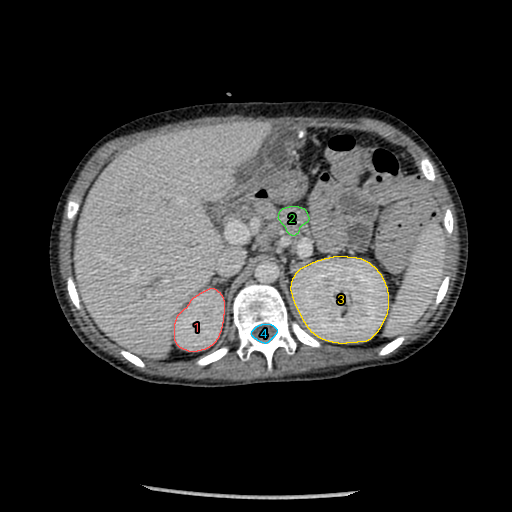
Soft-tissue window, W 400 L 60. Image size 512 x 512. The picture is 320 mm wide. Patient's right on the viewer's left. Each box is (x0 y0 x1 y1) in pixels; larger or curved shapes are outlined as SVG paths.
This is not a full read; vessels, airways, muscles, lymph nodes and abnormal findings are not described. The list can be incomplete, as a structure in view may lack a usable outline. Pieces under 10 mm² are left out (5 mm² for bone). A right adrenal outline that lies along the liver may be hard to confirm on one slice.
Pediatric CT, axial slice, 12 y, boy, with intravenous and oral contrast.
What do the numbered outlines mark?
1: right kidney
2: pancreas
3: left kidney
4: spinal canal
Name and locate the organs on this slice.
- Spinal canal: (251 324 277 343)
- Liver: outline M231 122H269L271 129L259 150L238 165L231 189L215 201L201 202L224 243L215 271L173 317L171 343L165 355L157 359L138 355L115 341L98 325L78 288L74 243L89 192L116 158L144 140Z; about 105.5 cm² on this slice
- Spleen: outline M431 221L439 225L445 240L444 261L439 282L431 300L416 320L401 333L390 337L385 336L383 332L411 252L420 233Z; about 14.0 cm² on this slice
- Stomach: (266 168 308 203); about 4.4 cm² on this slice
- Pancreas: (277 206 309 235); about 2.6 cm² on this slice
- Duodenum: outline M260 184H262L266 189L270 198L269 200H259L252 203L245 201L244 198Z; about 1.2 cm² on this slice
- Small intestine: outline M288 122L300 123L306 127L291 165L260 180L231 205H217V202L226 197L235 188L238 168L255 158L263 149L274 125Z; outline M374 147L395 151L400 158L403 176L372 197L378 210L367 250L321 251L310 229L309 193L323 170L344 187L357 183L366 173L362 151Z; about 32.9 cm² on this slice
- Large intestine: (324 132 363 184); outline M415 174H419L429 187L440 216L439 219L429 218L423 223L402 270L395 274L384 267L374 254L376 230L383 209L375 197L402 179Z; about 22.0 cm² on this slice
- Right adrenal gland: (209 276 224 285)
- Right kidney: (174 288 224 351); about 9.5 cm² on this slice
- Left kidney: outline M333 256L356 257L369 262L381 274L387 287V314L378 331L366 341L338 343L318 337L307 327L294 303L290 286L295 273L312 262Z; about 26.9 cm² on this slice
- Skeleton: (68 202 78 217); (68 279 79 307); (122 351 143 366); (198 348 226 365); outline M253 285L270 286L276 290L285 308L287 330L295 343L294 353H289L284 347L278 346L273 351L269 367L265 354L259 350L251 351L248 359H241L238 354L242 341L238 327L234 322V302L243 289Z with a hole M263 322L272 324L278 330L273 339L266 344L258 342L250 335L251 330Z; outline M294 324H296L319 344L317 346H311L302 342L294 331Z; (380 337 403 354); (421 159 434 179); (436 278 448 303); (444 210 453 232)
- Outer skin contour: outline M298 101L347 102L387 112L412 129L447 171L463 207L468 247L459 295L440 330L418 351L395 363L327 379L222 387L144 381L120 371L92 352L76 335L60 307L49 260L50 233L58 200L86 153L116 128L165 110L215 102Z